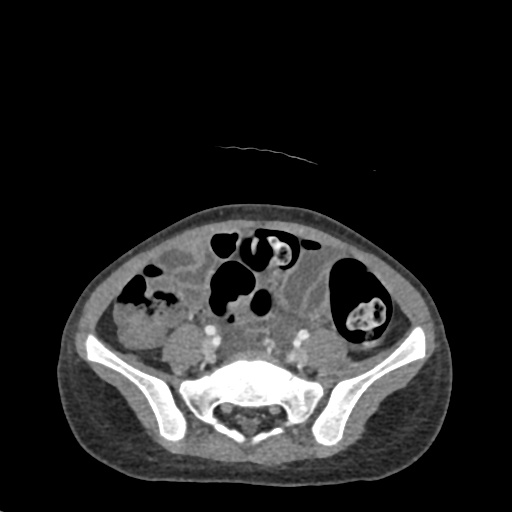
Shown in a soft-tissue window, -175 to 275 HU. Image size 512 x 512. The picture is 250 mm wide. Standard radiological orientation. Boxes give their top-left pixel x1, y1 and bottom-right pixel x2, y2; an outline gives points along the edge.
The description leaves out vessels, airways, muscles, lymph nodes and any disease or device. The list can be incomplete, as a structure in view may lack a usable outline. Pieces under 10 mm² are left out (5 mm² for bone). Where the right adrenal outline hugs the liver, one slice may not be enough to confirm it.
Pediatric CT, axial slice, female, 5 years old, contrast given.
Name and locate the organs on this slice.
Small bowel: outline [228, 229, 239, 231, 233, 254, 217, 262, 208, 272, 203, 303, 191, 302, 174, 287, 170, 271, 163, 264, 155, 261, 154, 256, 185, 241]; outline [303, 238, 327, 242, 345, 250, 327, 266, 325, 310, 314, 319, 295, 316, 279, 307, 276, 303, 275, 292, 269, 283, 271, 276, 285, 277, 298, 268, 303, 256]
Large bowel: outline [149, 262, 164, 267, 173, 289, 189, 303, 199, 304, 199, 307, 171, 327, 158, 346, 131, 350, 124, 347, 117, 338, 113, 302, 132, 274]; outline [257, 226, 293, 231, 301, 244, 300, 259, 295, 269, 285, 275, 271, 271, 259, 274, 259, 284, 268, 287, 273, 293, 274, 304, 269, 315, 242, 323, 230, 323, 214, 316, 207, 308, 208, 277, 219, 263, 236, 255, 240, 238]; outline [342, 256, 354, 256, 366, 262, 393, 297, 394, 315, 391, 325, 386, 334, 372, 345, 348, 342, 338, 335, 332, 325, 327, 295, 328, 271, 330, 265]
Bone: outline [90, 335, 128, 365, 165, 383, 175, 406, 185, 422, 185, 430, 181, 438, 174, 441, 165, 438, 160, 433, 158, 421, 148, 399, 133, 381, 107, 365, 88, 359, 86, 341]; outline [238, 360, 262, 360, 307, 382, 319, 384, 322, 394, 313, 411, 304, 420, 289, 423, 288, 412, 279, 403, 256, 406, 224, 401, 212, 408, 211, 415, 218, 424, 240, 434, 243, 440, 238, 441, 218, 431, 212, 423, 198, 417, 190, 408, 180, 392, 180, 385, 185, 381, 209, 376]; x1=253 y1=428 x2=281 y2=441; outline [417, 327, 422, 330, 424, 335, 423, 357, 396, 367, 375, 379, 362, 392, 351, 409, 340, 439, 331, 445, 320, 443, 312, 428, 327, 406, 333, 389, 341, 381, 364, 374, 381, 363]
Body surface (skin): outline [246, 203, 293, 206, 328, 216, 394, 258, 430, 295, 449, 345, 451, 392, 435, 439, 409, 466, 381, 479, 326, 486, 152, 481, 126, 475, 105, 465, 91, 456, 74, 437, 60, 400, 57, 364, 64, 327, 82, 292, 113, 261, 171, 224, 209, 208]